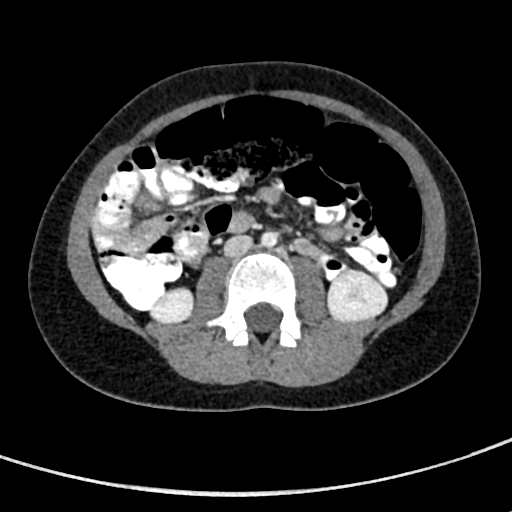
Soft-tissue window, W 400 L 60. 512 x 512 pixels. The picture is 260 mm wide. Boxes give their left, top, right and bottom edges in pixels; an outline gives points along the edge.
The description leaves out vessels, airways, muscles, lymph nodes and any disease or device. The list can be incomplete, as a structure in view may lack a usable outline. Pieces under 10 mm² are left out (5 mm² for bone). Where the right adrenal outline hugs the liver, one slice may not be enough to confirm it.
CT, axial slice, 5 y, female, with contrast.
On this slice:
Small intestine: outline (143, 142) (150, 143) (153, 153) (163, 163) (198, 186) (196, 198) (179, 213) (182, 219) (199, 216) (215, 200) (226, 200) (238, 210) (253, 214) (255, 223) (243, 232) (212, 240) (204, 257) (194, 264) (184, 262) (170, 232) (154, 237) (138, 253) (117, 247) (98, 249) (90, 233) (91, 215) (98, 194) (119, 160); outline (301, 162) (312, 162) (320, 173) (338, 185) (355, 187) (369, 204) (371, 225) (384, 240) (391, 256) (397, 280) (394, 287) (386, 287) (367, 270) (354, 264) (346, 265) (327, 280) (314, 257) (294, 250) (292, 243) (295, 238) (308, 238) (329, 254) (336, 251) (315, 232) (313, 212) (306, 204) (281, 195) (277, 205) (270, 205) (253, 192) (257, 187) (268, 184) (276, 173)
Large intestine: outline (167, 235) (175, 244) (182, 266) (181, 277) (175, 285) (159, 293) (146, 309) (135, 309) (108, 283) (98, 262) (97, 254) (102, 250) (112, 249) (137, 256) (142, 254) (154, 240); outline (253, 93) (290, 96) (320, 108) (332, 120) (368, 126) (400, 153) (415, 177) (423, 210) (421, 241) (411, 258) (403, 262) (394, 258) (387, 240) (373, 223) (372, 204) (356, 185) (334, 180) (310, 159) (280, 169) (260, 183) (241, 185) (233, 192) (222, 193) (179, 172) (156, 153) (154, 134) (165, 124) (204, 106)
Right kidney: outline (177, 287) (186, 287) (193, 294) (193, 306) (189, 318) (185, 321) (171, 324) (156, 321) (151, 317) (149, 313) (151, 305) (161, 295)
Left kidney: outline (348, 269) (359, 270) (369, 275) (385, 290) (387, 304) (378, 315) (355, 323) (340, 323) (330, 315) (328, 310) (328, 290) (332, 281) (340, 273)
Bones: outline (255, 254) (274, 256) (286, 265) (292, 275) (295, 289) (294, 310) (299, 323) (299, 335) (292, 346) (284, 345) (280, 340) (282, 311) (266, 301) (254, 303) (244, 311) (247, 340) (242, 345) (233, 343) (227, 337) (224, 328) (213, 323) (226, 309) (228, 287) (234, 269) (241, 260)
Skin surface: outline (249, 61) (316, 64) (361, 80) (394, 103) (426, 133) (448, 160) (463, 186) (480, 252) (481, 286) (477, 309) (463, 341) (451, 358) (434, 374) (404, 391) (361, 405) (319, 411) (268, 408) (181, 411) (148, 407) (110, 397) (78, 380) (56, 359) (38, 329) (27, 282) (32, 245) (54, 188) (80, 151) (123, 105) (151, 84) (199, 66)